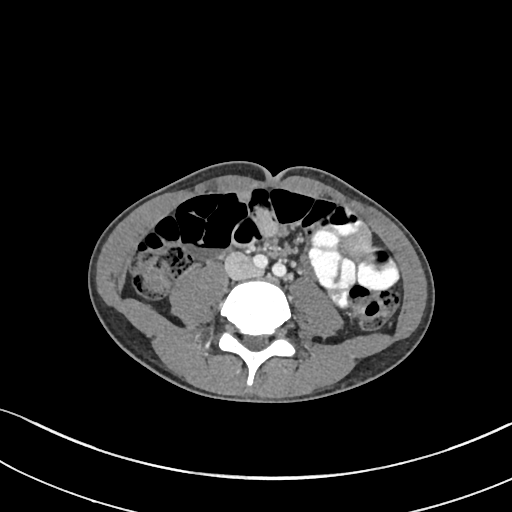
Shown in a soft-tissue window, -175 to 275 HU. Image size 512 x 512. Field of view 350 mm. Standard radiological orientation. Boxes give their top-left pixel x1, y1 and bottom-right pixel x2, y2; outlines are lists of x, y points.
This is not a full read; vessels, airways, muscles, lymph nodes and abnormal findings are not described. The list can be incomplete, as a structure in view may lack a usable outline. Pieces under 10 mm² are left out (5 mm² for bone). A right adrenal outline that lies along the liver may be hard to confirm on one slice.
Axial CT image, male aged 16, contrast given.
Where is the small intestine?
Outline [262, 186, 294, 190, 331, 200, 352, 210, 376, 234, 393, 260, 399, 280, 382, 289, 373, 289, 359, 282, 351, 284, 347, 289, 346, 308, 342, 311, 302, 268, 300, 254, 306, 238, 299, 225, 283, 237, 266, 238, 247, 248, 232, 249, 221, 262, 199, 261, 183, 245, 173, 213, 179, 203, 200, 193, 243, 191].
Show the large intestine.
Outline [168, 214, 175, 219, 179, 241, 192, 256, 193, 263, 176, 280, 166, 296, 157, 301, 151, 301, 134, 290, 128, 265, 138, 242]; x1=348 y1=284 x2=400 y2=330.
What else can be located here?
Bones: outline [225, 333, 228, 333, 245, 348, 252, 352, 259, 352, 264, 350, 278, 339, 283, 339, 288, 342, 293, 347, 294, 352, 289, 356, 272, 355, 264, 360, 258, 366, 255, 371, 253, 381, 251, 385, 249, 385, 247, 383, 248, 366, 246, 362, 239, 354, 232, 351, 223, 350, 219, 346, 219, 340]; outline [251, 281, 264, 281, 273, 284, 283, 292, 287, 301, 290, 316, 270, 334, 252, 335, 243, 333, 220, 312, 230, 292, 239, 284]
Skin surface: outline [233, 161, 251, 162, 271, 172, 305, 166, 332, 174, 383, 207, 411, 234, 429, 266, 435, 298, 425, 333, 402, 361, 366, 383, 324, 397, 290, 403, 253, 403, 207, 397, 179, 387, 136, 361, 112, 339, 94, 310, 88, 289, 90, 258, 104, 230, 124, 210, 145, 196, 202, 168]